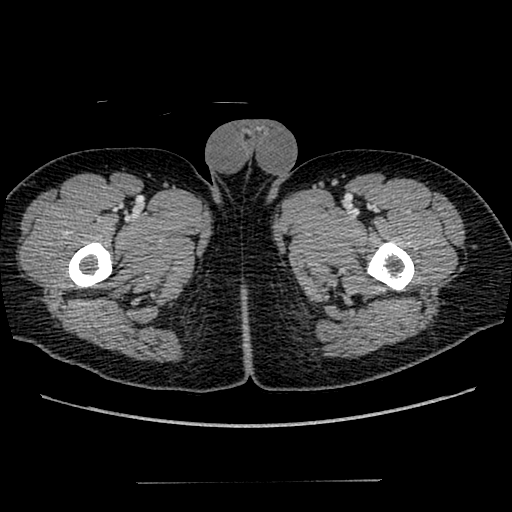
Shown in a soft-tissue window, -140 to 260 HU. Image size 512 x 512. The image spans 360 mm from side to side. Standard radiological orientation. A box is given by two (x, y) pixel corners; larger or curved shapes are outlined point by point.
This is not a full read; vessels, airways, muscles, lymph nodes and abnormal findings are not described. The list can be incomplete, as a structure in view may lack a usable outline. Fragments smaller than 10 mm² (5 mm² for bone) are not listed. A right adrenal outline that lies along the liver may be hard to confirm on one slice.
CT, axial slice, male, 15 years old, IV and oral contrast given.
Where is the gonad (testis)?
Outline (243, 119) (276, 120) (292, 134) (297, 153) (292, 167) (286, 173) (275, 175) (265, 171) (258, 164) (253, 153) (246, 163) (233, 173) (222, 173) (206, 164) (205, 147) (213, 131) (222, 124).
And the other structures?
Bones: outline (95, 242) (101, 244) (109, 253) (111, 261) (111, 273) (93, 285) (79, 286) (69, 276) (69, 272) (67, 270) (69, 263) (74, 254) (79, 249) (89, 243); outline (390, 242) (401, 248) (410, 257) (414, 266) (414, 274) (412, 278) (399, 290) (392, 288) (368, 273) (368, 266) (374, 254) (382, 244)
Skin surface: outline (243, 119) (273, 120) (283, 125) (293, 136) (297, 152) (304, 160) (340, 150) (390, 150) (426, 158) (463, 179) (486, 202) (510, 234) (510, 295) (501, 319) (454, 348) (407, 371) (366, 385) (319, 393) (274, 393) (251, 383) (203, 395) (133, 389) (62, 363) (16, 337) (1, 295) (0, 240) (1, 216) (8, 196) (17, 184) (55, 158) (94, 148) (156, 148) (172, 152) (201, 168) (212, 133) (228, 122)